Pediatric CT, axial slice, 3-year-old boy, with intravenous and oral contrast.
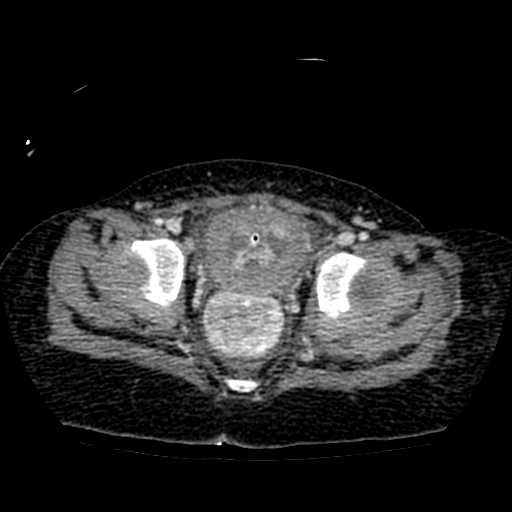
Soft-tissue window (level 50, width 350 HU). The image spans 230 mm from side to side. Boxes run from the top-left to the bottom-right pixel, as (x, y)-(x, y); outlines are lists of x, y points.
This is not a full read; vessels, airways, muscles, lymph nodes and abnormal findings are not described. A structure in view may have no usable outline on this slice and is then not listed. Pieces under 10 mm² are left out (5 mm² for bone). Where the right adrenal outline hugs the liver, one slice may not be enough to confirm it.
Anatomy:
[{"structure": "rectum", "location": ["outline (220, 291) (263, 295) (281, 304) (283, 333) (274, 349) (260, 358) (228, 358) (210, 348) (204, 334) (202, 313) (206, 301)"], "area": "9.5 cm²"},
{"structure": "urinary bladder", "location": ["outline (252, 205) (266, 205) (289, 212) (303, 223) (309, 235) (305, 263) (286, 283) (270, 291) (225, 287) (217, 281) (206, 260) (206, 237) (212, 219) (228, 210)"], "area": "15.0 cm²"},
{"structure": "bones", "location": ["outline (161, 239) (173, 242) (183, 257) (182, 278) (178, 292) (175, 298) (166, 305) (162, 305) (146, 297) (143, 288) (149, 285) (152, 272) (145, 259) (136, 250) (132, 250) (131, 248) (136, 241)", "(229, 380)-(255, 391)", "outline (340, 253) (355, 256) (364, 260) (364, 262) (348, 282) (345, 296) (349, 307) (345, 311) (339, 311) (338, 314) (333, 317) (329, 315) (328, 312) (322, 311) (319, 308) (317, 284) (322, 265) (331, 257)"]},
{"structure": "skin surface", "location": ["outline (210, 158) (257, 159) (310, 168) (364, 186) (430, 227) (479, 228) (510, 236) (510, 302) (483, 371) (463, 404) (445, 425) (432, 433) (402, 440) (250, 450) (105, 435) (75, 427) (56, 414) (24, 363) (1, 302) (1, 257) (31, 228) (52, 215) (106, 197) (152, 172)"]}]